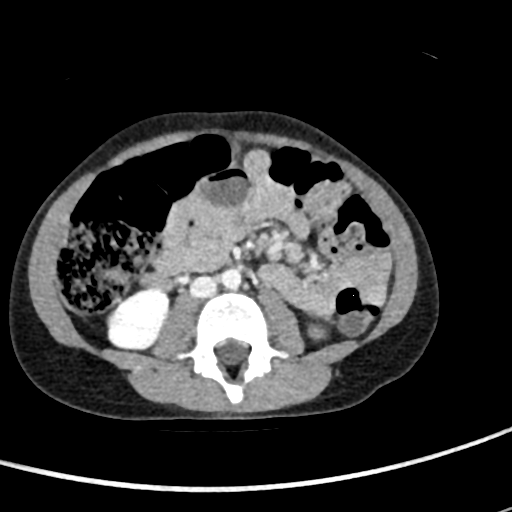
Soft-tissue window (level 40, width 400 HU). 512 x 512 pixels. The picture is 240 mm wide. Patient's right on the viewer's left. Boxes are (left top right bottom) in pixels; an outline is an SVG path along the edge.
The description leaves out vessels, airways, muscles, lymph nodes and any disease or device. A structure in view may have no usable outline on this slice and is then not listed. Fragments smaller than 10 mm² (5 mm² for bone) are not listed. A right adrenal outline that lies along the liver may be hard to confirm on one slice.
Transverse CT slice, 5 y, female, contrast given.
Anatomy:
Large intestine: outline M202 133L227 138L232 151L229 167L202 178L191 193L175 205L146 269L111 309L95 315L69 311L55 288V263L67 221L88 184L112 164Z; outline M283 145L302 148L337 162L388 228L392 237L390 249L378 253L325 257L316 247L315 231L309 217L295 207L294 190L275 183L268 175L271 165L268 154Z; (334 286 379 338). Right kidney at outline M145 289L160 290L168 298V311L157 339L149 347L142 350L125 349L114 345L108 338V326L106 324L108 314L131 295Z. Small intestine: outline M233 139L253 142L265 150L269 162L265 173L274 185L291 190L293 210L304 214L309 222L307 237L299 241L285 223L267 219L254 224L233 244L227 261L216 271H183L170 275L156 270L152 261L177 205L187 199L202 180L232 166Z; outline M390 252L392 267L383 305L365 301L362 290L357 285L347 284L335 292L333 314L329 321L299 310L258 274L261 266L280 262L287 265L299 280L316 284L327 279L348 258Z. Left kidney: (307 322 331 341). Bones at outline M228 293L244 295L256 304L265 322L268 345L286 354L285 357L273 355L269 359V371L246 381L244 374L249 366L248 358L252 346L233 337L217 342L212 350L215 364L224 381L241 387L242 398L236 403L230 400L218 381L194 370V359L190 355L179 357L195 349L197 326L206 304L211 299Z. Skin surface at outline M230 110L277 112L314 126L373 168L402 197L425 235L437 277V321L424 351L409 370L360 403L346 409L298 417L243 421H134L87 413L49 396L33 383L20 365L9 326L13 267L34 215L76 166L123 128L168 112Z.